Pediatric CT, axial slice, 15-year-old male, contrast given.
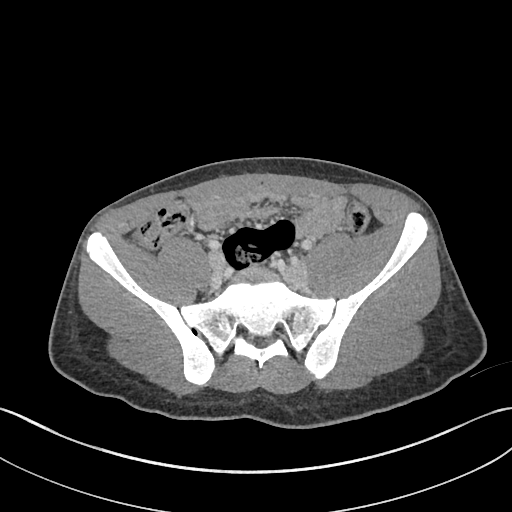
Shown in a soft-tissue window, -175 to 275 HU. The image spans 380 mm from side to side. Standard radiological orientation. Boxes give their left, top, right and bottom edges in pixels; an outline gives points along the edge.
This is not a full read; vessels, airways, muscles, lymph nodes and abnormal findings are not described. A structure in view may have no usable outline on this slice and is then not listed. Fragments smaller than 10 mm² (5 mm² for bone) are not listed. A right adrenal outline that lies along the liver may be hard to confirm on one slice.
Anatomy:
[{"structure": "large intestine", "location": ["outline (175, 200) (182, 200) (187, 207) (189, 215) (187, 226) (180, 232) (165, 239) (156, 250) (147, 250) (135, 244) (131, 239) (133, 231) (159, 208)", "outline (280, 218) (289, 219) (295, 228) (295, 237) (287, 249) (259, 265) (240, 272) (232, 270) (227, 265) (221, 252) (220, 244) (229, 232) (242, 225) (264, 227)", "outline (352, 200) (357, 200) (362, 203) (367, 208) (370, 214) (369, 224) (367, 228) (360, 234) (352, 233) (348, 230) (345, 225) (346, 208) (349, 202)"]},
{"structure": "small intestine", "location": ["outline (260, 184) (283, 195) (318, 199) (347, 196) (341, 229) (327, 233) (315, 241) (305, 236) (296, 238) (294, 218) (302, 213) (304, 208) (286, 201) (279, 212) (267, 219) (237, 219) (217, 229) (204, 231) (198, 227) (186, 201) (233, 198)"]},
{"structure": "skeleton", "location": ["outline (412, 212) (425, 220) (424, 240) (404, 264) (358, 307) (343, 333) (333, 367) (321, 378) (306, 367) (305, 360) (318, 334) (328, 325) (319, 324) (305, 345) (297, 350) (284, 324) (277, 321) (264, 334) (250, 331) (241, 322) (235, 326) (234, 338) (241, 338) (258, 349) (281, 340) (287, 355) (274, 355) (261, 367) (257, 359) (234, 351) (233, 338) (220, 353) (199, 329) (190, 327) (212, 355) (214, 367) (205, 383) (189, 381) (184, 374) (181, 345) (170, 327) (150, 305) (97, 264) (86, 249) (88, 238) (99, 232) (130, 277) (146, 293) (174, 306) (180, 313) (182, 306) (209, 302) (230, 285) (238, 283) (255, 285) (278, 281) (301, 296) (333, 298) (337, 302) (361, 290) (384, 268)"]},
{"structure": "outer skin contour", "location": ["outline (269, 156) (312, 158) (359, 168) (402, 184) (426, 202) (437, 220) (449, 257) (485, 335) (485, 353) (477, 366) (422, 399) (359, 419) (309, 429) (276, 427) (245, 418) (174, 419) (143, 411) (114, 397) (93, 393) (62, 375) (50, 359) (50, 329) (78, 240) (94, 215) (120, 198) (180, 172) (224, 160)"]}]